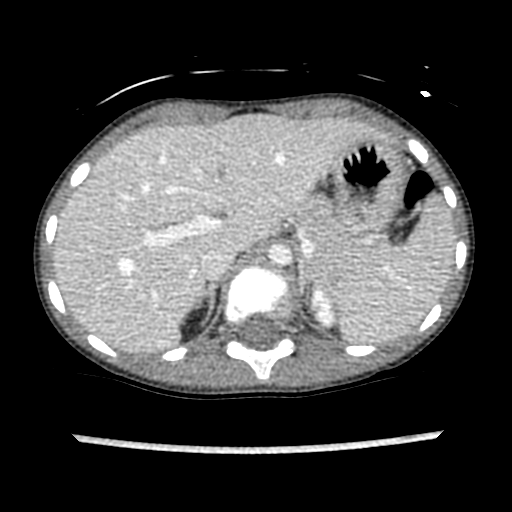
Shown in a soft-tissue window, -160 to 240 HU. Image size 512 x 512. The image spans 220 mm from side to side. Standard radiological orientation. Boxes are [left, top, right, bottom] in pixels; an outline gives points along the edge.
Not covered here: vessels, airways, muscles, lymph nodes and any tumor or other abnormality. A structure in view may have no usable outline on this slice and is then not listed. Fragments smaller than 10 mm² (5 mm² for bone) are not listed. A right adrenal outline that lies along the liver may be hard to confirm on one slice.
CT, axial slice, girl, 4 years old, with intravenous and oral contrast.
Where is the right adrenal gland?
At [196, 281, 217, 326].
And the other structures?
Spinal canal: [240, 315, 280, 351]
Liver: outline 260,113 297,120 317,117 353,120 373,127 387,139 360,138 345,146 326,167 307,203 293,218 241,251 204,285 181,322 180,335 173,346 155,352 132,352 103,342 74,316 57,274 58,229 70,198 101,160 135,134 162,127 205,128 238,116
Spleen: outline 431,194 440,198 454,230 452,262 442,293 421,321 404,335 380,344 348,341 334,302 336,287 401,245 420,223 426,200
Stomach: outline 365,141 381,142 394,147 408,166 395,214 386,226 377,230 364,229 348,222 336,207 331,189 332,172 341,155 351,146
Pancreas: outline 312,200 316,200 323,205 343,229 360,239 368,247 372,254 372,259 366,267 354,273 348,273 333,265 323,255 298,219
Small intestine: [311, 288, 335, 326]
Large intestine: [401, 168, 435, 221]
Bones: [45, 215, 57, 242]; [48, 281, 64, 312]; [70, 163, 89, 186]; [88, 335, 115, 356]; [163, 347, 186, 360]; [226, 267, 286, 321]; outline 284,339 288,339 293,344 292,351 288,355 278,358 274,362 270,368 269,375 265,379 259,378 253,368 246,361 234,358 227,352 228,344 232,341 241,344 247,349 253,349 256,351 267,351 275,348; [346, 345, 374, 356]; [408, 140, 428, 163]; [420, 304, 440, 330]; [444, 186, 456, 207]; [455, 242, 466, 268]
Skin surface: outline 321,92 363,96 401,116 436,148 466,196 474,231 471,276 454,315 427,346 397,367 338,387 304,393 218,396 177,393 126,379 94,364 63,338 49,319 37,290 33,267 34,235 40,211 53,184 101,129 126,110 158,98 250,100